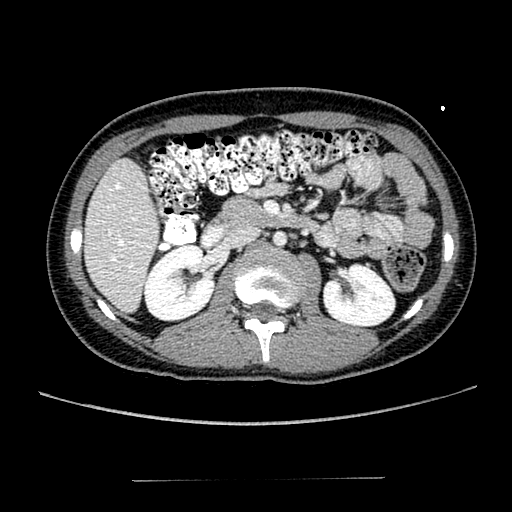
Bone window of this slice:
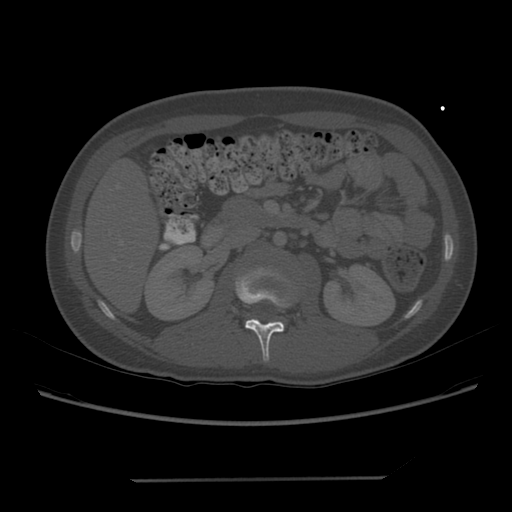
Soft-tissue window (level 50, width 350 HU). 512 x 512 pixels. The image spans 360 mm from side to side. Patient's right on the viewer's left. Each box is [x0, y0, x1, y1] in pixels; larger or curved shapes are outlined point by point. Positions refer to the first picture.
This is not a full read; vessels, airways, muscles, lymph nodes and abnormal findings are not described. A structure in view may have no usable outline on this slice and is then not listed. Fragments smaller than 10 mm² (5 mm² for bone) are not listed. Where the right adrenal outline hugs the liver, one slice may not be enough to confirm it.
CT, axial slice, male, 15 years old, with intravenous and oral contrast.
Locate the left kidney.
Outline 351,264 362,264 374,271 387,284 393,294 395,308 391,315 379,324 359,326 345,323 332,317 325,308 323,291 329,280 339,282 346,296 350,297 355,293 358,285 347,269.
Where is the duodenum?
Outline 216,216 225,220 229,224 230,228 217,243 211,247 205,248 200,243 202,234 207,225; [254, 217, 310, 227].
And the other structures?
Liver: outline 123,157 143,170 159,228 139,304 130,314 119,310 95,286 84,259 84,234 90,200 105,172
Right kidney: outline 184,245 199,247 202,256 194,273 186,268 180,273 180,282 185,289 190,289 200,278 211,278 214,280 212,294 206,304 191,315 175,320 159,319 152,315 146,306 144,293 146,280 152,267 162,257
Large bowel: outline 283,128 297,133 323,129 344,135 351,129 361,134 371,130 380,145 375,152 345,157 321,168 312,166 308,174 298,173 291,180 281,177 263,180 241,193 228,191 219,196 201,186 197,189 201,203 195,208 199,218 195,242 158,251 162,223 145,167 157,146 184,132 204,131 210,136 231,134 237,137 248,133 273,134; [382, 244, 427, 293]
Pancreas: [221, 196, 267, 225]
Small bowel: [246, 182, 288, 197]; outline 391,151 408,158 423,181 426,192 424,208 434,220 429,244 420,247 391,241 384,246 378,259 345,257 330,247 319,245 310,224 326,221 339,208 346,206 362,212 390,212 402,216 407,205 396,183 389,177 380,190 365,189 350,177 335,189 309,184 306,178 314,172 326,172 351,158 383,155
Vertebral canal: [253, 301, 277, 321]
Bone: [70, 230, 81, 251]; [98, 300, 114, 319]; outline 261,267 263,271 268,271 273,275 267,273 260,275 259,277 254,278 251,281 249,287 251,290 253,289 254,291 265,289 272,293 278,300 278,305 268,299 262,299 253,303 245,303 240,299 236,293 236,278 240,278 242,276 251,274; outline 252,318 257,319 262,324 266,324 269,321 280,321 284,325 283,331 275,331 272,333 268,347 269,358 266,361 262,357 262,350 257,335 253,330 245,327 245,321; [404, 300, 421, 317]; [444, 234, 453, 260]
Body surface (skin): outline 271,86 323,88 377,98 401,108 428,132 457,172 473,215 475,268 459,313 445,332 424,351 384,371 317,387 296,387 273,381 184,381 124,369 101,359 82,343 64,319 48,278 48,223 56,195 71,164 103,126 136,107 191,92